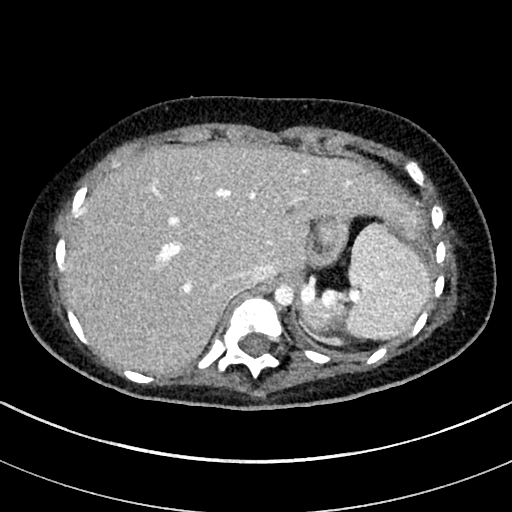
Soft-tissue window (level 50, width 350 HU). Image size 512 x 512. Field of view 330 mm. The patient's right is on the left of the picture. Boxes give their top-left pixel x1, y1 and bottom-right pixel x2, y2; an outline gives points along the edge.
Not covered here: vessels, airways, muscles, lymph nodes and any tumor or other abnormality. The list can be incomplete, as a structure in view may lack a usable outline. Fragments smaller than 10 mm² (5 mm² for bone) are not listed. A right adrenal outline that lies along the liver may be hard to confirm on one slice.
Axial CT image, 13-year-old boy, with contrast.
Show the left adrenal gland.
Outline [300, 321, 313, 334, 320, 337, 338, 337, 342, 340, 342, 343, 340, 345, 334, 345, 316, 339, 301, 326, 299, 323]; 1.1 cm².
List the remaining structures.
Spinal canal: x1=241 y1=334 x2=269 y2=356
Liver: outline [172, 148, 273, 150, 344, 159, 359, 166, 408, 204, 419, 216, 421, 228, 414, 231, 375, 212, 356, 215, 325, 213, 314, 217, 304, 242, 304, 264, 291, 271, 270, 264, 254, 267, 248, 283, 225, 297, 207, 341, 189, 362, 168, 371, 127, 367, 105, 356, 93, 344, 70, 303, 65, 283, 68, 239, 88, 198, 103, 179, 142, 154]; 185.0 cm²
Spleen: outline [373, 223, 383, 225, 413, 251, 429, 279, 428, 294, 418, 314, 402, 332, 386, 339, 361, 337, 346, 328, 350, 310, 363, 298, 349, 278, 352, 248, 358, 234]; 29.3 cm²
Stomach: x1=308 y1=216 x2=348 y2=265; 6.7 cm²
Pancreas: x1=299 y1=299 x2=346 y2=331; 4.6 cm²
Right adrenal gland: outline [240, 288, 243, 288, 244, 290, 239, 291, 227, 301, 223, 312, 219, 318, 221, 308, 226, 299]
Bones: x1=56 y1=240 x2=65 y2=266; x1=68 y1=312 x2=85 y2=341; x1=73 y1=188 x2=86 y2=209; x1=125 y1=371 x2=151 y2=382; outline [255, 298, 265, 300, 273, 307, 280, 326, 279, 340, 271, 340, 266, 333, 261, 331, 249, 331, 239, 338, 237, 346, 252, 358, 258, 358, 267, 353, 277, 360, 277, 364, 262, 367, 255, 377, 243, 362, 229, 363, 222, 370, 219, 363, 227, 353, 228, 349, 226, 347, 210, 364, 204, 368, 199, 367, 199, 363, 211, 350, 216, 340, 219, 340, 224, 347, 226, 346, 225, 335, 231, 325, 230, 322, 234, 311, 246, 300]; x1=305 y1=350 x2=328 y2=363; x1=368 y1=348 x2=385 y2=363; x1=407 y1=163 x2=423 y2=183; x1=413 y1=313 x2=426 y2=334; x1=432 y1=207 x2=442 y2=227; x1=435 y1=276 x2=443 y2=295; x1=436 y1=243 x2=445 y2=262
Skin surface: outline [192, 96, 344, 100, 394, 112, 428, 132, 461, 170, 489, 229, 495, 261, 495, 296, 481, 332, 453, 359, 403, 385, 340, 403, 256, 412, 135, 399, 87, 379, 55, 358, 35, 337, 26, 321, 18, 281, 22, 233, 37, 196, 70, 156, 114, 122, 152, 104]